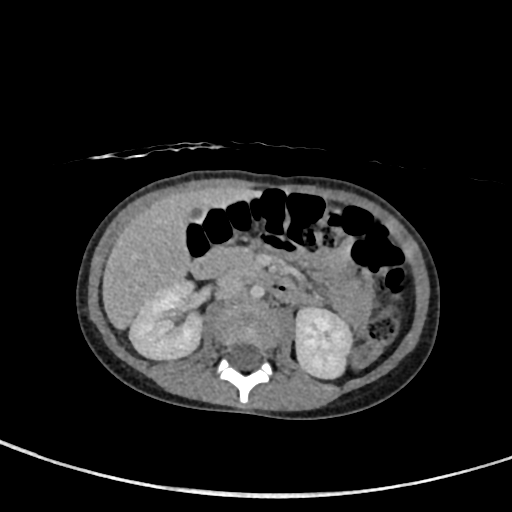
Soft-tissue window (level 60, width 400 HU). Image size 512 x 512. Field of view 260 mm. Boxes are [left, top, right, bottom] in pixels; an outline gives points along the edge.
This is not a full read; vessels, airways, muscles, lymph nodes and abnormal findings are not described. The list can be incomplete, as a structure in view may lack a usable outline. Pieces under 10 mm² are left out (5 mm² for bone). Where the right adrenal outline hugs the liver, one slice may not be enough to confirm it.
Transverse CT slice, 4 y, girl, contrast given.
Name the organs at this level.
Liver, gallbladder, pancreas, duodenum, small intestine, large intestine, right kidney and left kidney.
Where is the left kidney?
Outline 303,307 329,310 340,317 349,327 352,335 349,356 345,370 339,377 332,379 317,377 308,373 300,364 296,351 295,322 299,310.
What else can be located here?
Liver: outline 218,188 245,188 261,193 215,207 192,206 183,232 187,250 185,275 148,295 138,305 129,323 124,328 116,327 106,309 102,278 120,234 141,213 160,202
Gallbladder: [191, 207, 203, 219]
Pancreas: [211, 246, 260, 282]
Duodenum: [191, 256, 227, 279]; outline 262,271 290,280 295,288 291,300 283,301 277,298 271,290 259,283 257,279
Small intestine: outline 264,234 288,240 313,254 322,248 337,249 346,238 353,239 348,257 354,265 371,273 373,286 367,323 355,339 350,325 335,311 319,305 306,304 296,307 293,304 297,286 301,285 313,296 321,297 332,286 331,279 324,271 307,261 289,261 254,250 252,242
Large intestine: outline 270,187 306,192 362,207 376,215 401,246 406,258 406,283 399,330 390,345 366,370 360,373 352,371 350,358 352,346 365,330 372,314 374,279 369,269 357,265 350,258 354,243 351,235 343,238 337,247 320,247 315,252 272,233 263,233 255,239 240,235 233,244 215,244 204,255 191,255 186,242 189,223 201,220 211,209 259,198
Right kidney: outline 180,280 193,283 190,294 176,305 161,312 156,321 169,320 174,328 179,328 184,324 188,313 197,312 201,318 199,344 191,353 179,358 146,357 133,346 129,338 136,314 149,297
Skeleton: outline 223,360 227,362 229,367 244,377 249,376 254,372 260,370 265,363 270,367 271,373 268,375 268,380 266,382 260,382 254,385 248,392 247,401 242,402 240,400 239,389 228,380 222,379 220,377 221,372 218,369
Outer skin contour: outline 202,169 238,169 279,177 315,176 347,181 385,200 413,226 427,246 437,272 439,320 431,351 407,384 387,399 354,413 324,419 280,419 167,403 128,386 99,361 82,333 76,308 78,272 92,234 106,215 136,190 162,178